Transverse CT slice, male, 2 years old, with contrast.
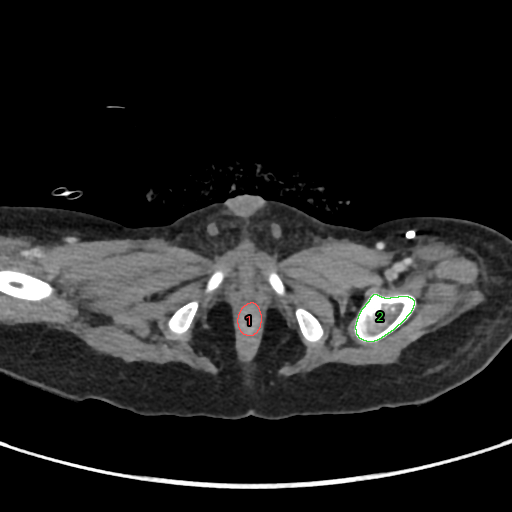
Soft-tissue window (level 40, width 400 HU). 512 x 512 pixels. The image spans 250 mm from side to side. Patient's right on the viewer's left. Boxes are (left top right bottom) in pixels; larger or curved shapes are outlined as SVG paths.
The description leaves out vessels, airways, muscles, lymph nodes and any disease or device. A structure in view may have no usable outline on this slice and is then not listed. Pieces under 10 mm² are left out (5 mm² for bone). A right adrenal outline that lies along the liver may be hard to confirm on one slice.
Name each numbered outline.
1: rectum
2: left proximal femur
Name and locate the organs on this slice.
- Rectum: outline M250 302H253L258 306L261 314V322L260 327L256 333L253 335H246L240 331L237 323V318L241 308Z; 1.6 cm²
- Prostate: (244 288 255 299)
- Left proximal femur: outline M373 294L385 298L408 296L414 300V305L406 318L393 330L377 340L366 341L358 337L355 325L361 309Z; 4.6 cm²
- Other bones: outline M1 271H14L23 273L46 283L51 290L48 295L36 300H28L7 294L1 291Z; outline M192 302H195L197 304V307L188 327L180 333L173 331L169 326V321L179 309Z; (208 272 221 289); (270 274 282 293); outline M299 309H302L309 313L318 322L322 330V333L318 339L311 341L307 339L302 333L296 316V312Z
- Skin surface: outline M242 194H255L321 222L356 229L398 218L441 216L482 224L510 236V345L476 375L421 405L287 419L141 415L98 401L67 399L1 376V207L57 206L127 226L163 227L195 210Z